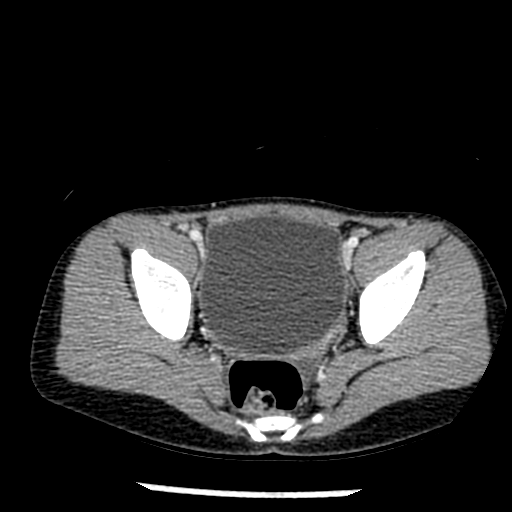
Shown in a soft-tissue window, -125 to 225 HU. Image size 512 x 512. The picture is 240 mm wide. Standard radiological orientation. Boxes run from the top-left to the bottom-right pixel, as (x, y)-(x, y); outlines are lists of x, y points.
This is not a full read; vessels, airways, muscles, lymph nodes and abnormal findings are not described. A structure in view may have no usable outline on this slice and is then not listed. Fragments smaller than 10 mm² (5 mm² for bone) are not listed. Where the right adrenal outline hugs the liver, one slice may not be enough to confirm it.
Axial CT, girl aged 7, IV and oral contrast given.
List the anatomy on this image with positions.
[{"structure": "bladder", "location": ["outline (255, 216) (277, 216) (323, 224) (340, 233) (339, 258) (345, 276) (341, 313) (326, 337) (293, 354) (262, 355) (228, 349) (209, 335) (204, 323) (200, 284) (206, 260) (207, 228)"]},
{"structure": "rectum", "location": ["outline (234, 358) (273, 358) (293, 364) (299, 370) (304, 385) (303, 398) (297, 408) (290, 413) (271, 414) (245, 413) (234, 408) (226, 392) (226, 370) (229, 361)"]},
{"structure": "bone", "location": ["outline (136, 249) (144, 249) (153, 258) (176, 269) (189, 285) (188, 324) (179, 339) (173, 340) (163, 336) (150, 325) (142, 312) (132, 276) (131, 255)", "outline (274, 416) (285, 416) (292, 418) (294, 422) (290, 426) (300, 426) (292, 438) (288, 440) (284, 440) (281, 438) (287, 431) (285, 429) (269, 429) (260, 431) (260, 433) (265, 437) (265, 439) (258, 441) (251, 436) (248, 430) (243, 425) (238, 423) (238, 421) (240, 421) (255, 425) (256, 420) (259, 418)", "outline (418, 250) (423, 253) (425, 268) (414, 302) (403, 319) (387, 335) (375, 343) (368, 343) (362, 334) (359, 322) (360, 297) (363, 291) (377, 277) (397, 265) (411, 252)"]},
{"structure": "body surface (skin)", "location": ["outline (252, 196) (290, 196) (364, 210) (428, 213) (451, 222) (476, 244) (499, 282) (505, 310) (495, 344) (479, 379) (461, 407) (445, 424) (386, 447) (334, 457) (215, 455) (171, 447) (126, 433) (61, 407) (40, 391) (30, 368) (34, 328) (52, 271) (75, 238) (101, 220) (133, 208)"]}]